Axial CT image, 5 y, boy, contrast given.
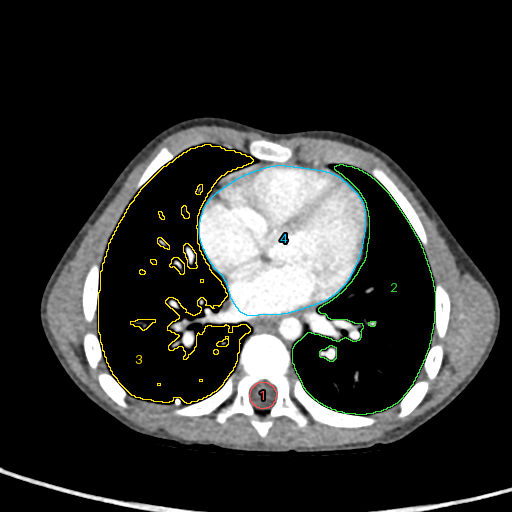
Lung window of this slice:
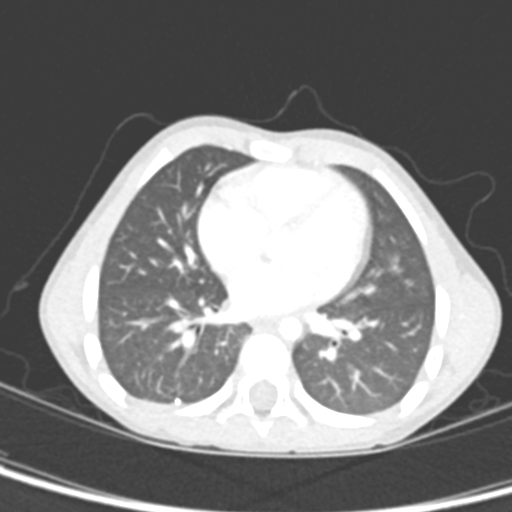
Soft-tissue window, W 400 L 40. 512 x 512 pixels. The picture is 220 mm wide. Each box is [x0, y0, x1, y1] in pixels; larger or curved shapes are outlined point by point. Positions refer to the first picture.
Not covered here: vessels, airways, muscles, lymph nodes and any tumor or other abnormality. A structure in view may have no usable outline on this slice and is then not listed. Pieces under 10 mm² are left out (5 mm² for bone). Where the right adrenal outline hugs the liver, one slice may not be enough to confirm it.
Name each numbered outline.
1: spinal canal
2: left lung
3: right lung
4: heart
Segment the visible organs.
- Spinal canal: [249, 382, 276, 408]
- Right lung: outline 204,144 240,152 253,161 222,175 207,194 197,216 199,249 211,271 221,281 227,296 214,308 205,305 206,301 201,297 197,301 201,310 195,315 185,312 176,299 169,297 165,302 179,318 167,329 179,336 168,348 172,350 182,346 185,359 196,345 197,333 201,334 207,325 226,324 231,332 232,326 246,324 250,331 239,340 233,370 210,395 190,403 179,397 169,402 142,399 131,395 118,382 102,350 98,332 100,271 108,243 140,189 163,166 190,148 with a hole 186,243 196,254 195,268 187,265 183,251 with a hole 174,257 184,264 182,274 169,265 with a hole 138,319 155,321 143,330 130,323
- Left lung: outline 339,164 362,170 389,193 423,248 435,291 431,340 413,384 397,403 366,414 344,413 318,402 305,390 292,363 292,348 307,332 337,341 344,337 355,341 361,336 361,323 330,319 318,311 357,273 365,259 369,237 366,203 359,191 334,169 with a hole 330,345 336,348 336,357 332,361 319,355
- Heart: outline 275,165 322,170 345,181 364,205 363,243 350,277 328,299 288,313 246,315 235,306 226,282 207,258 199,238 199,221 205,204 220,189 245,174
- Esophagus: [255, 316, 276, 329]
- Bones: [83, 266, 98, 320]; [84, 334, 100, 367]; [99, 374, 125, 406]; outline 164,148 171,154 172,157 161,165 145,181 139,184 148,166; outline 229,380 231,380 231,392 223,401 208,413 191,416 182,415 177,412 179,410 197,404 211,397 218,392; outline 261,334 278,339 288,354 288,364 283,375 288,383 289,399 296,412 305,420 305,424 302,426 289,416 273,416 271,414 278,398 278,389 266,378 254,382 248,390 248,400 253,411 251,415 235,412 227,416 223,422 218,420 218,416 234,404 238,396 238,385 248,375 241,361 244,347 253,336; [252, 141, 290, 161]; [252, 420, 271, 436]; outline 296,382 299,382 305,393 321,406 334,412 368,418 373,421 370,424 364,426 337,427 323,423 315,419 306,407 296,397 294,392; outline 375,170 382,172 410,204 422,225 426,237 425,242 420,238 395,198 374,174; [400, 382, 427, 416]; [425, 346, 442, 378]; [436, 286, 450, 336]
- Skin surface: outline 198,118 230,120 274,132 332,131 346,134 381,151 411,179 483,274 498,306 497,333 487,358 471,381 445,407 403,437 355,453 250,455 176,443 137,431 100,407 73,381 54,353 43,327 41,307 48,281 74,237 134,157 167,129